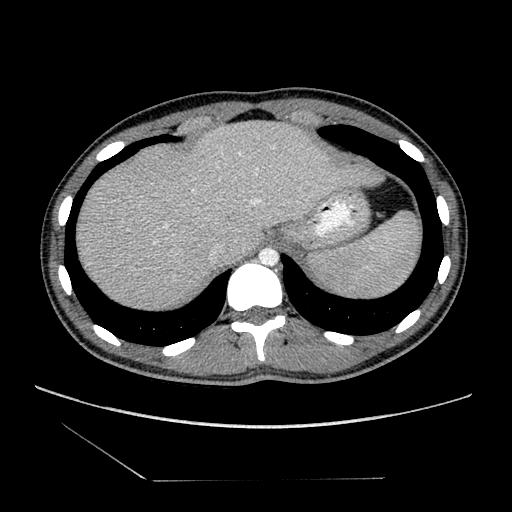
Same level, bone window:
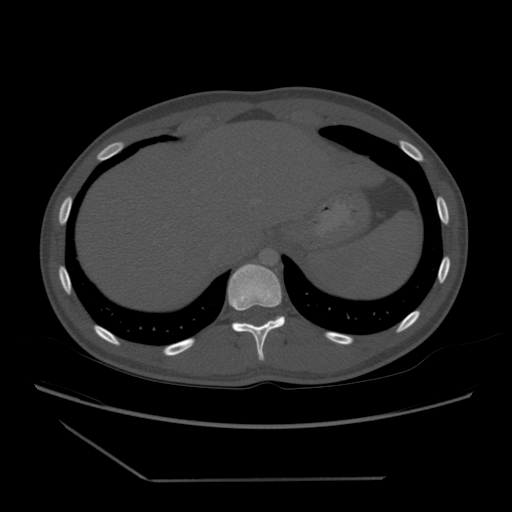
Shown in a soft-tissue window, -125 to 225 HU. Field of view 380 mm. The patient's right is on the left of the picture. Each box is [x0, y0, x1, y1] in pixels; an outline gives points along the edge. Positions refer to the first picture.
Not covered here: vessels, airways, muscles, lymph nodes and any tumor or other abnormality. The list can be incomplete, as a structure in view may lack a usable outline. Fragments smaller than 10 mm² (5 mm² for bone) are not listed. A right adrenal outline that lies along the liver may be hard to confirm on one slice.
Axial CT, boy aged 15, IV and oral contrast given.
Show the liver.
Outline 246,121 295,125 337,164 369,167 379,172 384,180 370,187 354,186 333,191 303,217 271,226 253,251 222,268 195,296 178,307 139,309 119,303 104,293 82,265 76,244 78,216 95,182 147,148 165,146 189,150 210,131.
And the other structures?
- Right lung: outline 164,135 169,138 140,147 92,182 83,196 73,228 75,258 84,274 106,298 130,310 180,310 193,302 216,278 228,274 223,304 209,324 184,339 165,345 149,345 119,337 99,325 86,310 66,268 66,223 76,195 100,163 135,142
- Spinal canal: [247, 306, 267, 324]
- Stomach: outline 353,189 361,190 369,202 372,217 365,233 352,240 318,249 298,249 278,239 276,230 279,227 304,220 330,196
- Left lung: outline 327,126 358,128 394,144 414,160 425,174 441,226 443,253 431,288 400,321 374,333 343,333 313,323 294,306 284,284 282,258 286,256 316,288 326,294 347,300 378,300 407,282 422,255 424,221 412,188 400,176 367,155 321,135 320,129
- Spleen: outline 403,209 411,211 417,218 419,246 409,275 396,289 378,297 351,298 330,291 316,279 306,260 308,251 353,242
- Bones: [58, 196, 71, 224]; outline 60,266 62,266 65,269 69,277 71,290 68,294 62,287 59,279 58,270; outline 95,325 111,333 119,342 119,344 116,345 101,338 93,328; outline 118,141 123,144 122,148 119,151 102,160 99,160 97,158 97,155 106,146; outline 189,338 192,338 194,342 186,350 174,356 167,356 163,352 167,346; [228, 264, 281, 310]; outline 282,315 285,318 284,324 280,327 270,330 264,340 264,358 262,360 258,358 254,337 249,332 237,332 231,327 231,325 236,321 250,323 254,325 261,325 268,320 275,319 277,316; [325, 332, 352, 345]; outline 416,310 418,310 420,313 418,318 409,327 400,332 397,332 396,330 400,323 410,313; outline 400,140 406,141 417,148 421,153 423,159 419,161 407,154 401,148 399,142; [437, 196, 449, 224]; [438, 256, 450, 283]
- Skin surface: outline 294,87 340,92 384,109 413,130 448,170 465,208 467,253 459,288 442,320 420,343 396,359 361,375 329,383 262,381 238,387 182,385 132,375 97,359 72,337 60,321 42,276 42,224 50,198 64,175 106,130 156,104 201,92 259,92